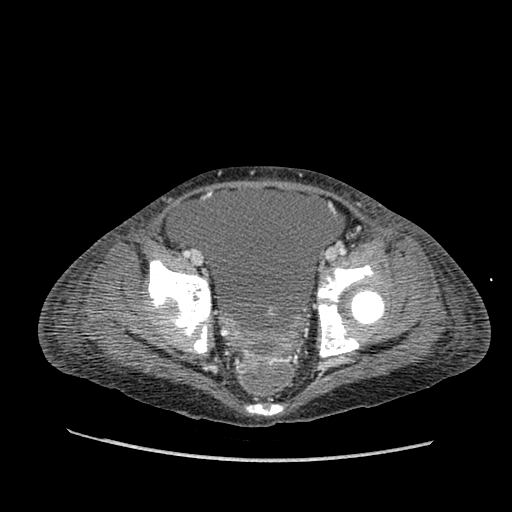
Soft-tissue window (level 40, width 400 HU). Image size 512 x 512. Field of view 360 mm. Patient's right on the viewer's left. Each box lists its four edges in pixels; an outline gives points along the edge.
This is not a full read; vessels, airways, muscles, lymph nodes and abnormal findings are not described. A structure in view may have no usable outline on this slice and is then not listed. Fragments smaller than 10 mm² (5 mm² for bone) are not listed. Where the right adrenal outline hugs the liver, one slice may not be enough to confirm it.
Pediatric CT, axial slice, 12 y, boy.
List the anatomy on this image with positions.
Rectum: outline (250, 357) (270, 357) (287, 360) (294, 367) (294, 373) (290, 383) (282, 391) (271, 396) (261, 397) (246, 392) (236, 379) (236, 367) (241, 361); about 9.6 cm² on this slice
Left femoral head: outline (362, 292) (371, 292) (377, 295) (382, 302) (381, 314) (378, 318) (370, 322) (363, 322) (358, 320) (354, 316) (352, 310) (352, 303) (354, 298); about 3.9 cm² on this slice
Other bones: outline (155, 260) (158, 260) (171, 271) (193, 278) (200, 278) (207, 284) (210, 301) (209, 314) (189, 334) (176, 324) (182, 312) (174, 298) (167, 296) (163, 302) (156, 305) (150, 296) (148, 290) (150, 264); outline (204, 327) (207, 330) (206, 348) (204, 351) (198, 351) (195, 349) (194, 343) (200, 337) (202, 329); outline (257, 404) (259, 404) (265, 410) (269, 410) (273, 405) (277, 405) (281, 409) (278, 412) (272, 414) (257, 413) (254, 411) (250, 411) (248, 409) (249, 407) (253, 407); outline (364, 266) (368, 266) (371, 270) (371, 273) (345, 286) (338, 294) (337, 299) (335, 301) (332, 301) (327, 297) (320, 297) (318, 295) (318, 292) (321, 288) (325, 287) (330, 281) (333, 281) (336, 278) (335, 271) (337, 268) (349, 269) (361, 268); outline (321, 305) (335, 306) (345, 330) (343, 335) (346, 339) (355, 339) (358, 344) (356, 348) (334, 355) (321, 355) (320, 346) (322, 341) (322, 328) (320, 322) (320, 314) (318, 310) (319, 306)
Outer skin contour: outline (236, 166) (281, 166) (325, 174) (359, 190) (424, 230) (462, 269) (485, 306) (490, 339) (483, 357) (460, 373) (379, 405) (267, 427) (240, 427) (193, 419) (148, 405) (53, 366) (40, 346) (38, 321) (48, 293) (65, 270) (98, 239) (169, 190) (204, 172)